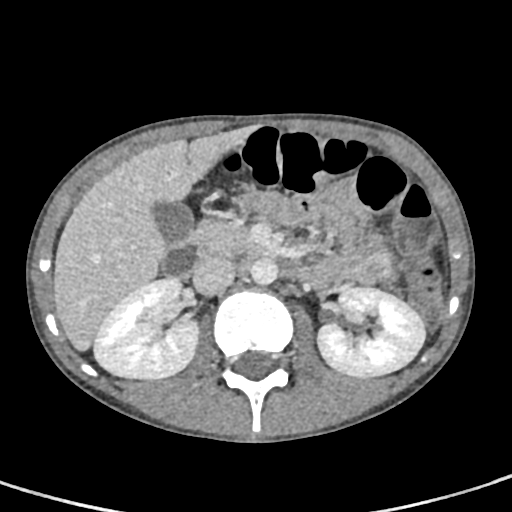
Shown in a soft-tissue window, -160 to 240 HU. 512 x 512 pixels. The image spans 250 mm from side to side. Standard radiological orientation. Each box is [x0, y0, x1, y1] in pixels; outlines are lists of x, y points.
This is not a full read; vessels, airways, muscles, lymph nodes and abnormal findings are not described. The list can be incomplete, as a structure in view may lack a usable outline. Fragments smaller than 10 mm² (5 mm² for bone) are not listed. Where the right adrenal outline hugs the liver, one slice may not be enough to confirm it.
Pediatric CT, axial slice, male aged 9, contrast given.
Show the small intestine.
Outline 351,178 357,203 368,212 369,219 391,237 397,278 384,285 347,281 315,291 308,281 297,282 280,277 277,256 287,260 331,258 343,248 340,239 311,222 286,229 272,227 250,218 247,208 235,197 261,191 276,191 286,197 307,196.
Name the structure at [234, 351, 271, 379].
Spinal canal.
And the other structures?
Liver: outline 259,124 228,148 184,196 159,198 149,203 149,219 163,243 156,273 149,281 119,299 100,321 89,345 82,351 78,350 58,317 54,284 64,230 86,194 111,170 158,145
Right kidney: outline 170,279 179,281 180,297 162,310 160,328 166,331 179,320 197,323 197,344 190,362 174,375 158,379 123,377 105,369 93,350 104,319 133,291
Gallbladder: [150, 200, 193, 243]
Duodenum: [161, 241, 205, 277]; [220, 248, 255, 267]
Pancreas: [192, 219, 247, 257]
Large intestine: outline 265,125 358,140 372,152 391,158 423,188 442,230 434,248 434,258 447,294 443,319 432,334 404,293 392,235 372,219 370,211 356,195 355,175 336,179 309,193 295,193 276,185 260,185 247,172 217,173 212,169 225,153
Left kidney: outline 355,287 372,288 390,294 408,304 421,318 425,326 423,344 404,366 374,377 355,377 335,370 322,356 318,333 327,323 337,324 354,341 370,340 383,330 382,319 377,311 348,312 341,306 340,295
Bones: [40, 260, 49, 271]; [46, 315, 57, 334]; [82, 364, 95, 375]; outline 244,291 272,296 287,310 291,319 292,333 289,341 278,352 248,348 234,358 232,355 227,356 218,345 214,334 218,310 228,297; outline 278,369 283,370 287,374 287,382 283,386 271,387 264,394 259,411 260,428 258,431 254,431 252,429 253,412 250,399 243,390 237,387 230,387 227,384 223,374 225,371 229,370 235,374 243,376 248,380 258,382; [450, 297, 458, 313]
Skin surface: outline 310,113 361,118 399,130 429,154 455,190 471,233 475,278 467,324 440,370 410,397 374,417 329,433 270,443 217,441 160,429 108,407 74,384 42,345 32,322 26,290 26,259 32,231 46,200 61,179 82,158 108,140 153,122 196,115